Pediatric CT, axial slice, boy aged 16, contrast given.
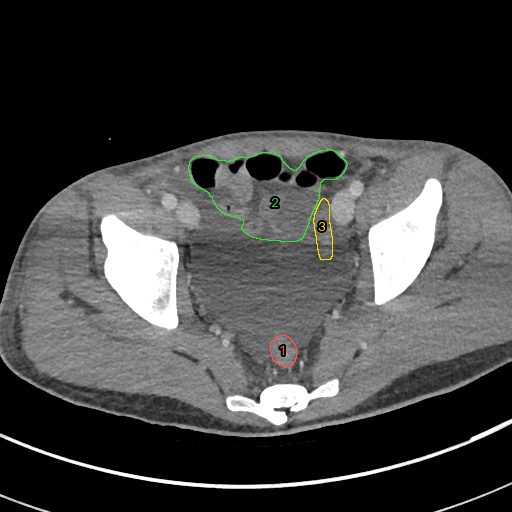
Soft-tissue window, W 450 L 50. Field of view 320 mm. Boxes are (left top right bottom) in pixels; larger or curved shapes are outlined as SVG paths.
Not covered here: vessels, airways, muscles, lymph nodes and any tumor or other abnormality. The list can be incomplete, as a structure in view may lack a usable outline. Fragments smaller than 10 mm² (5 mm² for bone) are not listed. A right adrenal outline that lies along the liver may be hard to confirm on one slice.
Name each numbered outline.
1: rectum
2: small bowel
3: large bowel
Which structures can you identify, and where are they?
- Small bowel: outline M326 149L336 151L347 165L338 178L324 179L320 183L319 198L303 237L297 241L268 240L248 235L241 229L243 221L222 213L209 194L192 182L188 170L189 161L198 155L228 161L261 152L279 155L295 170L308 155Z
- Rectum: (270 334 297 367)
- Large bowel: (313 198 332 259)
- Bone: outline M111 214L132 229L173 242L177 247L178 323L174 328L155 325L139 315L121 298L105 276L107 248L102 239L101 223L105 216Z; outline M334 379L338 381V390L333 396L310 399L307 405L298 411H292L290 406L283 405L275 407L273 409L275 411L284 412L287 418L281 424L272 423L266 418L250 411L231 410L226 403L228 397L237 395L258 404L261 393L266 388L276 384H296L304 387L309 394Z; outline M431 178L439 182L442 200L436 215L429 255L419 273L402 292L377 304L368 239L370 228L407 207Z
- Body surface (skin): outline M253 130H313L367 138L442 142L465 150L491 168L511 190L510 364L450 393L382 415L294 435L241 438L155 425L75 405L28 383L1 362V288L28 226L49 200L73 182L97 170L214 136Z